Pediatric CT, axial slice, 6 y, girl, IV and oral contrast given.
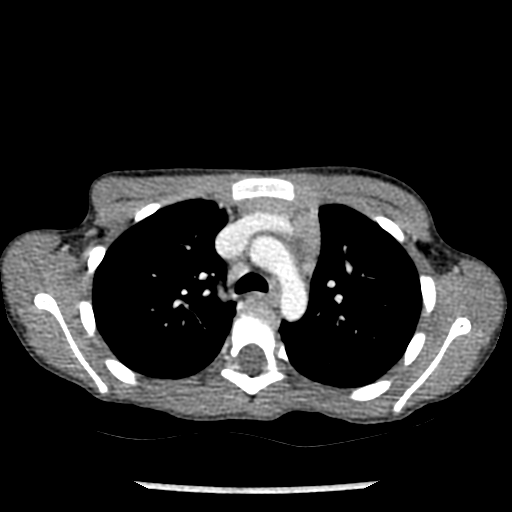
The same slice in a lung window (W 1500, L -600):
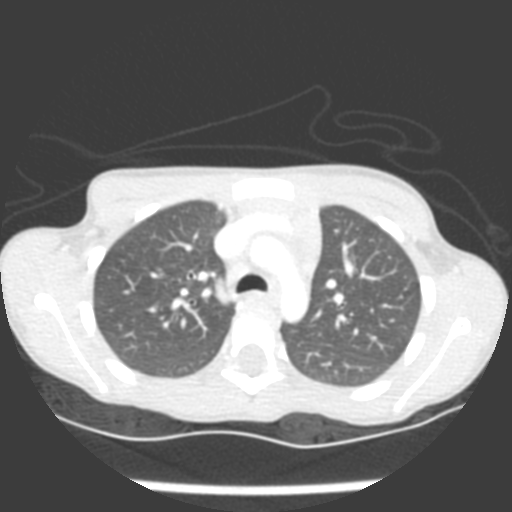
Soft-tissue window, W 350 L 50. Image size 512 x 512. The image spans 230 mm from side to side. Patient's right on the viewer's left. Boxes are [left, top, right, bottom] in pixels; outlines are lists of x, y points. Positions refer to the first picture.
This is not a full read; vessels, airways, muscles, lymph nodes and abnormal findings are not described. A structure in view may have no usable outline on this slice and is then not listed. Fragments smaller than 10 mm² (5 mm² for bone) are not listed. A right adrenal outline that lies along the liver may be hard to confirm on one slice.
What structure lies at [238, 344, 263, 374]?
Spinal canal.
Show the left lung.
Outline 333,205 354,210 386,232 411,261 419,282 419,314 403,352 380,375 362,385 333,385 301,373 292,364 280,332 284,322 298,322 308,309 312,278 322,250 320,210 with a hole 352,241 354,243 347,256 354,265 354,271 349,276 343,269 341,245.
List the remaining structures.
- Right lung: outline 189,200 212,202 225,215 224,224 213,236 213,249 223,262 225,276 216,278 214,271 202,270 193,277 201,282 212,278 215,282 213,294 222,304 232,302 235,312 219,350 206,365 181,377 148,375 129,367 100,332 94,314 94,278 106,253 126,232 159,210 with a hole 175,297 185,299 198,312 205,331 184,308 171,308
- Esophagus: [241, 292, 279, 311]
- Bones: outline 39,293 47,294 55,301 69,334 79,352 84,360 105,385 106,390 104,392 100,391 95,380 76,357 56,317 50,311 46,309 41,309 34,303 34,298; [79, 302, 94, 334]; [87, 247, 104, 271]; [106, 360, 133, 383]; [135, 204, 159, 220]; outline 244,316 261,319 269,328 274,340 274,368 281,374 280,379 269,383 255,393 247,392 224,377 221,373 222,370 229,369 233,372 254,378 264,376 273,370 268,367 269,362 264,350 254,342 245,344 235,355 232,355 232,332 234,324; [233, 178, 293, 200]; [278, 348, 287, 360]; [353, 381, 388, 400]; [375, 217, 403, 240]; outline 462,317 466,318 469,321 469,331 464,334 456,336 449,343 437,365 409,395 400,409 396,411 394,409 395,404 429,367 439,353 452,324 458,318; [405, 334, 424, 364]; [420, 277, 435, 311]
- Skin surface: outline 325,165 361,167 400,180 424,202 441,235 456,248 486,264 501,282 507,306 493,348 476,375 451,396 401,419 380,424 357,424 305,412 262,421 192,421 96,397 40,365 16,335 1,303 1,247 31,230 64,227 76,222 85,210 93,184 103,175 146,168 265,169